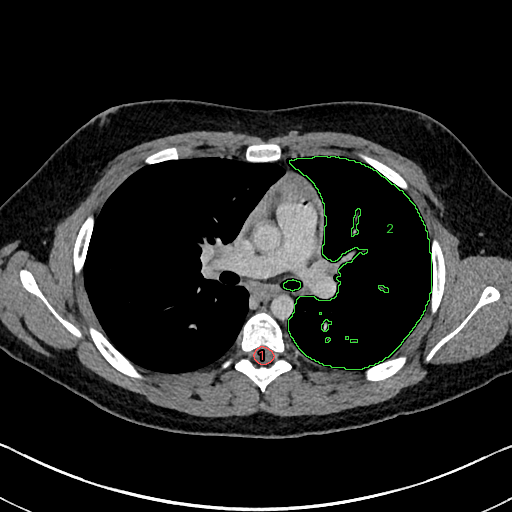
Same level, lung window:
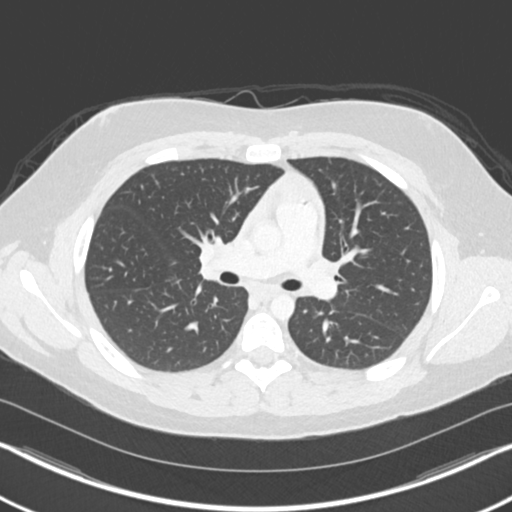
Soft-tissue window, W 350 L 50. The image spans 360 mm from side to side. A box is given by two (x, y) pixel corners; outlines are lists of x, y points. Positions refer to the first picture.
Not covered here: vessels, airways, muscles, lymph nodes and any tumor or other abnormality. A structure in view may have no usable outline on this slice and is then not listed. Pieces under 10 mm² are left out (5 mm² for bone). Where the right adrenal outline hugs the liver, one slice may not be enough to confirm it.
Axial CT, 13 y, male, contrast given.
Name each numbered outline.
1: spinal canal
2: left lung
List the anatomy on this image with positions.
Right lung at outline (196, 158) (271, 164) (273, 182) (230, 241) (224, 242) (214, 236) (210, 242) (203, 235) (202, 240) (196, 242) (201, 249) (199, 273) (206, 280) (221, 284) (221, 274) (232, 272) (238, 278) (234, 285) (247, 291) (247, 312) (233, 342) (206, 365) (187, 371) (157, 371) (133, 361) (104, 330) (86, 290) (84, 265) (94, 225) (107, 200) (126, 180) (145, 166) with a hole (194, 322) (198, 329) (189, 329) (187, 326). Heart: outline (291, 198) (308, 201) (315, 207) (318, 215) (318, 249) (307, 265) (306, 276) (298, 270) (288, 270) (259, 279) (235, 271) (227, 258) (232, 244) (248, 239) (252, 227) (258, 222) (273, 220) (278, 206). Thymus: outline (288, 172) (293, 172) (302, 177) (314, 189) (321, 202) (323, 220) (319, 220) (318, 209) (311, 201) (300, 196) (289, 197) (278, 204) (275, 208) (273, 218) (258, 220) (250, 227) (247, 238) (237, 240) (236, 238) (249, 215) (264, 196). Esophagus: (245, 280)-(279, 300). Spinal canal: (253, 346)-(274, 364). Left lung: (283, 279)-(300, 291); outline (314, 156) (338, 156) (376, 170) (415, 205) (429, 239) (431, 292) (423, 314) (388, 357) (362, 369) (331, 367) (311, 359) (298, 348) (288, 331) (288, 319) (294, 311) (296, 299) (299, 296) (314, 296) (319, 300) (333, 298) (340, 283) (336, 279) (340, 275) (338, 269) (359, 252) (367, 251) (355, 247) (335, 261) (322, 254) (326, 224) (324, 204) (314, 184) (289, 163) (291, 159) with a hole (358, 208) (358, 232) (352, 236) (353, 218) with a hole (326, 319) (331, 323) (324, 331) (321, 325). The bones are at outline (22, 270) (28, 271) (32, 275) (38, 289) (48, 304) (63, 320) (70, 323) (79, 331) (80, 334) (78, 336) (72, 333) (56, 317) (39, 296) (28, 291) (24, 287) (20, 278) (20, 272); outline (88, 219) (92, 220) (91, 234) (83, 263) (81, 267) (76, 271) (73, 261) (74, 246) (82, 226); outline (92, 329) (101, 334) (105, 338) (129, 363) (138, 376) (130, 376) (116, 369) (103, 356) (92, 338) (90, 332); outline (172, 148) (174, 148) (176, 151) (176, 158) (168, 158) (152, 163) (146, 160) (154, 154); outline (242, 360) (247, 360) (256, 369) (268, 369) (279, 360) (287, 362) (291, 366) (291, 368) (276, 376) (265, 386) (264, 390) (262, 391) (261, 388) (251, 378) (243, 372) (236, 369) (236, 364); (242, 313)-(283, 351); (247, 144)-(279, 161); outline (365, 158) (375, 160) (394, 171) (403, 179) (405, 182) (405, 187) (396, 184) (370, 164); outline (398, 358) (404, 358) (404, 362) (396, 372) (380, 380) (371, 380) (368, 378) (368, 371) (373, 367); outline (488, 286) (495, 288) (499, 293) (499, 297) (496, 300) (480, 306) (471, 315) (459, 331) (443, 343) (434, 352) (433, 355) (429, 359) (427, 359) (427, 357) (434, 347) (442, 339) (454, 331) (471, 313) (477, 305) (483, 291); (432, 242)-(445, 311). Skin surface: outline (168, 98) (251, 110) (276, 110) (326, 102) (375, 102) (415, 110) (445, 126) (489, 176) (511, 195) (511, 372) (459, 397) (415, 413) (332, 433) (268, 439) (192, 435) (133, 423) (97, 407) (1, 351) (1, 203) (96, 115) (121, 104).